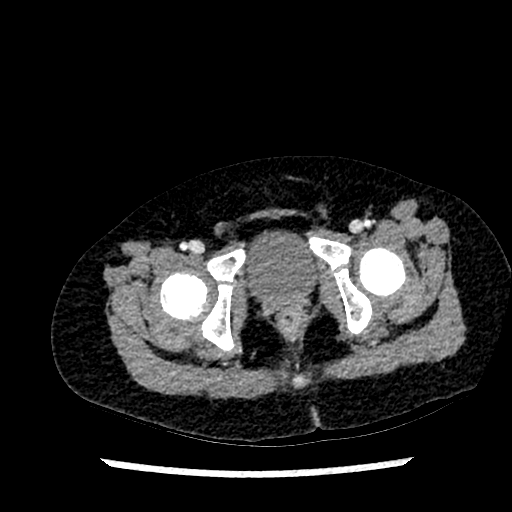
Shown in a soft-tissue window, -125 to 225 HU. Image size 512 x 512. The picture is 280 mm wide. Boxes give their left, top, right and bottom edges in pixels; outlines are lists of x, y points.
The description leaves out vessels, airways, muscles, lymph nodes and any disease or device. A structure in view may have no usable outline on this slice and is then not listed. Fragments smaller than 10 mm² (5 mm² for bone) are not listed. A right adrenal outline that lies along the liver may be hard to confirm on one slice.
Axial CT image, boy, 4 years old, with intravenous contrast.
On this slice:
[{"structure": "right femoral head", "location": ["left=160, top=274, right=206, bottom=319"]},
{"structure": "urinary bladder", "location": ["outline (271, 230) (285, 230) (296, 234) (311, 253) (315, 265) (315, 280) (308, 290) (299, 295) (271, 300) (256, 296) (250, 288) (248, 277) (250, 246) (254, 238)"]},
{"structure": "rectum", "location": ["left=275, top=305, right=304, bottom=340"]},
{"structure": "left proximal femur", "location": ["left=360, top=248, right=405, bottom=295"]},
{"structure": "other bones", "location": ["left=201, top=284, right=233, bottom=350", "left=207, top=249, right=245, bottom=281", "outline (312, 237) (319, 237) (331, 241) (336, 241) (347, 246) (350, 249) (350, 254) (347, 263) (341, 264) (333, 270) (331, 266) (323, 258) (317, 255) (310, 247) (309, 240)", "outline (343, 268) (347, 269) (350, 281) (369, 300) (371, 306) (372, 313) (369, 321) (366, 326) (358, 333) (351, 332) (347, 326) (345, 306) (334, 275) (334, 273) (337, 273)"]},
{"structure": "skin surface", "location": ["outline (276, 156) (336, 156) (373, 164) (444, 190) (464, 201) (481, 217) (510, 260) (511, 272) (510, 298) (493, 349) (477, 381) (453, 397) (378, 423) (254, 443) (176, 433) (105, 409) (73, 392) (54, 360) (51, 325) (62, 286) (79, 258) (131, 212) (166, 190) (217, 168)"]}]